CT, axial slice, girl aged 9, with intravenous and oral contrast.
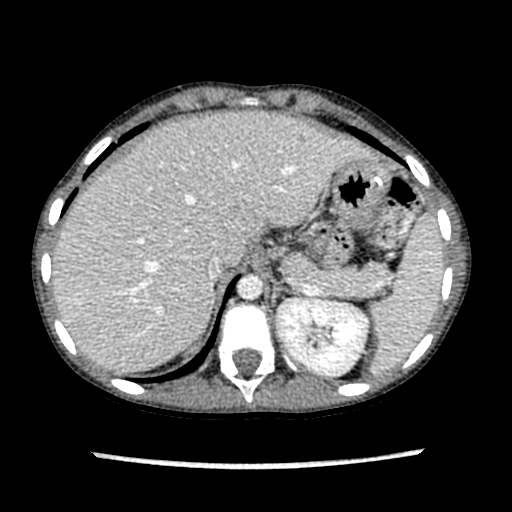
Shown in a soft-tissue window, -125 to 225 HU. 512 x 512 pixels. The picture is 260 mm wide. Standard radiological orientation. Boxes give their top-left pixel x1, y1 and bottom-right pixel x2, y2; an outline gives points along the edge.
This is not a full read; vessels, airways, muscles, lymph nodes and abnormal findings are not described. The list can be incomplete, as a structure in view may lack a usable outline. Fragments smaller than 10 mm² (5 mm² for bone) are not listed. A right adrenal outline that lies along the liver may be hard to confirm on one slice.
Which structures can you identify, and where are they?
[{"structure": "vertebral canal", "location": ["x1=232 y1=347 x2=260 y2=373"]},
{"structure": "right lung", "location": ["x1=95 y1=146 x2=114 y2=165", "outline [141, 126, 143, 128, 140, 131, 128, 139, 120, 142, 124, 135, 135, 128]", "outline [213, 334, 214, 338, 211, 346, 203, 360, 194, 369, 170, 379, 158, 379, 160, 377, 174, 372, 191, 361, 207, 344]"]},
{"structure": "left lung", "location": ["outline [351, 128, 364, 132, 376, 139, 391, 153, 391, 155, 384, 153, 356, 137, 350, 132, 349, 129]"]},
{"structure": "liver", "location": ["outline [246, 110, 288, 114, 354, 142, 373, 155, 348, 161, 333, 170, 323, 183, 314, 208, 299, 223, 292, 226, 265, 225, 247, 242, 240, 262, 226, 269, 216, 281, 199, 330, 186, 346, 138, 370, 113, 370, 98, 365, 82, 352, 68, 332, 54, 296, 53, 258, 70, 210, 99, 175, 155, 129, 187, 118]"]},
{"structure": "spleen", "location": ["outline [426, 212, 435, 217, 443, 252, 441, 285, 435, 310, 413, 349, 389, 369, 371, 374, 368, 370, 378, 340, 370, 307, 389, 296, 394, 289, 414, 224]"]},
{"structure": "stomach", "location": ["outline [366, 161, 379, 162, 386, 166, 390, 172, 390, 179, 382, 195, 372, 228, 357, 230, 345, 223, 339, 216, 333, 201, 333, 183, 340, 170, 353, 163]"]},
{"structure": "pancreas", "location": ["outline [292, 250, 306, 256, 322, 271, 365, 264, 370, 261, 381, 261, 387, 265, 387, 269, 392, 275, 392, 283, 386, 292, 374, 297, 339, 299, 307, 294, 295, 288, 280, 271, 282, 259]"]},
{"structure": "small bowel", "location": ["x1=297 y1=220 x2=353 y2=267"]},
{"structure": "large bowel", "location": ["outline [394, 172, 404, 176, 413, 185, 420, 199, 422, 211, 414, 219, 401, 246, 394, 253, 384, 253, 371, 245, 370, 238, 380, 215]"]},
{"structure": "right adrenal", "location": ["outline [215, 290, 216, 296, 203, 340, 197, 350, 188, 359, 183, 359, 183, 355, 186, 350, 200, 338, 203, 332]"]},
{"structure": "left adrenal", "location": ["outline [270, 279, 276, 279, 288, 288, 303, 295, 278, 290, 276, 292, 276, 299, 272, 307, 271, 297, 273, 283]"]},
{"structure": "left kidney", "location": ["outline [291, 297, 347, 302, 368, 317, 363, 347, 346, 373, 334, 378, 322, 377, 298, 365, 287, 353, 276, 331, 275, 320, 277, 306]"]},
{"structure": "bone", "location": ["x1=41 y1=254 x2=50 y2=282", "x1=49 y1=199 x2=62 y2=224", "x1=55 y1=321 x2=75 y2=353", "x1=85 y1=137 x2=110 y2=163", "x1=112 y1=379 x2=143 y2=394", "outline [242, 306, 253, 306, 264, 314, 270, 344, 273, 349, 273, 370, 253, 389, 250, 401, 246, 399, 241, 389, 221, 370, 219, 349, 223, 340, 225, 316, 232, 308] with a hole [243, 346, 253, 347, 262, 353, 261, 363, 252, 375, 254, 378, 247, 382, 233, 376, 237, 370, 231, 359, 232, 351]", "x1=242 y1=98 x2=259 y2=106", "x1=339 y1=383 x2=369 y2=395", "outline [428, 334, 432, 336, 430, 344, 414, 362, 404, 367, 404, 364, 409, 359, 410, 354, 423, 338]", "x1=406 y1=156 x2=428 y2=185", "x1=437 y1=209 x2=450 y2=239", "x1=441 y1=268 x2=452 y2=299"]},
{"structure": "body surface (skin)", "location": ["outline [198, 81, 251, 85, 307, 84, 337, 92, 365, 106, 393, 127, 441, 176, 465, 222, 471, 251, 470, 276, 463, 301, 443, 341, 409, 380, 373, 399, 326, 411, 184, 413, 140, 405, 107, 393, 78, 376, 59, 355, 45, 329, 32, 283, 32, 245, 44, 204, 65, 173, 114, 119, 153, 94]"]}]